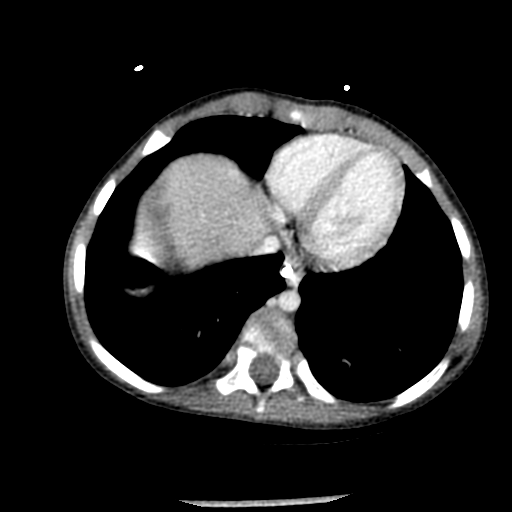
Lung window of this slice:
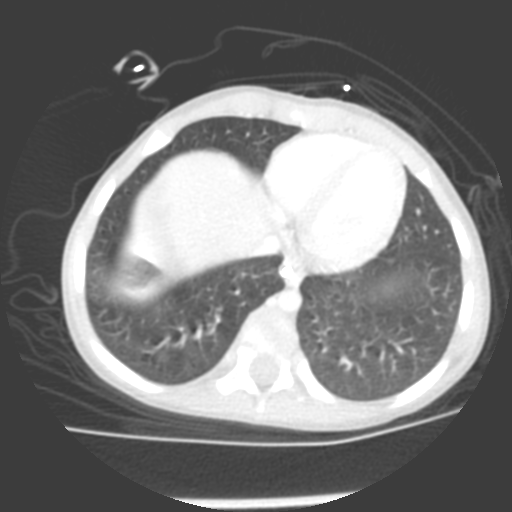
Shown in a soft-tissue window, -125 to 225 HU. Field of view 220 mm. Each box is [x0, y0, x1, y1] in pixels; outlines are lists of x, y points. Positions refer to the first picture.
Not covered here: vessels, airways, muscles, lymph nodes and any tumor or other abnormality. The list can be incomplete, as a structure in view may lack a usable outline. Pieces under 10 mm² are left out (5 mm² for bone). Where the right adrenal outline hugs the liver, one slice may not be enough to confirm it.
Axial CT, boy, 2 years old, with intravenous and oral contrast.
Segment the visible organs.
Right lung: outline 213,116 275,120 288,124 291,136 271,152 258,174 222,151 189,151 167,161 137,196 123,244 124,266 128,270 135,274 134,267 145,262 158,274 141,284 135,283 134,274 126,274 114,283 113,290 142,302 155,296 166,285 208,268 233,260 274,254 282,257 277,273 284,286 247,315 223,356 208,371 190,381 166,385 151,381 131,369 111,353 96,334 86,307 86,255 100,215 114,191 135,168 167,145 180,129. Large intestine at [123, 249, 172, 295]. Liver at outline 193,154 212,154 231,162 259,191 280,227 263,237 248,253 205,261 193,267 183,266 170,252 166,242 156,197 156,181 176,160. The spinal canal is at [247, 353, 281, 386]. The heart is at outline 317,132 349,136 388,149 396,158 404,179 401,208 385,242 361,262 331,272 317,271 308,263 298,242 294,217 269,190 265,177 272,157 281,146 294,138. The esophagus is at [280, 262, 296, 280]. Left lung at outline 407,170 435,200 451,226 459,249 462,287 457,319 441,358 414,383 381,399 345,399 329,391 316,378 300,347 300,284 309,274 339,274 358,268 386,246 402,214. The bones are at [73, 244, 84, 291]; outline 93,341 143,381 160,388 160,391 146,391 121,378 97,356 92,347; [93, 180, 114, 214]; [142, 131, 169, 154]; outline 240,347 249,348 255,352 255,355 249,363 247,371 257,390 256,392 251,393 245,389 238,388 229,393 224,394 218,389 216,384 218,380 230,373 238,363 238,350; [247, 324, 272, 349]; [272, 360, 292, 391]; [289, 109, 307, 126]; outline 302,360 306,362 309,372 314,380 332,398 333,401 325,401 315,397 308,391 305,383 297,371 298,365; outline 443,363 446,365 444,370 430,387 410,401 401,405 394,405 399,395 419,382 436,367; [417, 170, 431, 185]; [452, 218, 469, 257]; [459, 282, 473, 329]. Skin surface at outline 233,88 260,88 307,98 336,100 366,109 410,137 433,161 459,200 483,259 488,289 487,322 479,349 470,364 425,404 374,425 331,431 299,430 207,417 161,407 128,393 96,371 78,347 66,309 64,263 70,236 88,201 114,166 156,123 197,99.